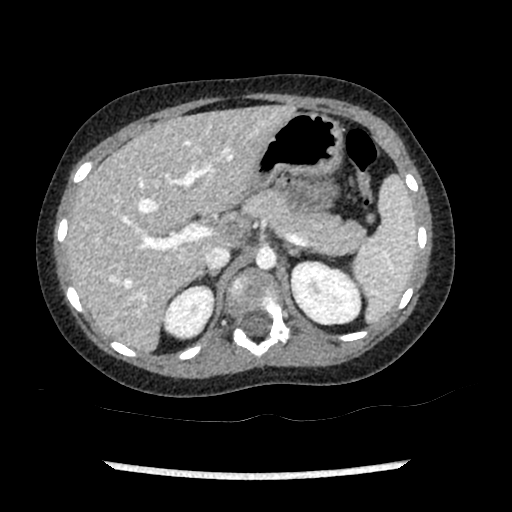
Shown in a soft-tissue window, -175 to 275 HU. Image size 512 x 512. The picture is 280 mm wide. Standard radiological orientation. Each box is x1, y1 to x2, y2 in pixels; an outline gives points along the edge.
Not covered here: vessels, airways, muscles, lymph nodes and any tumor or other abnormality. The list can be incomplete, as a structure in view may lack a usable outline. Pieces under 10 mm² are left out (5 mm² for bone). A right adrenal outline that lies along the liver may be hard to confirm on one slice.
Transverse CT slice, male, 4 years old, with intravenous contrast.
Outlined structures:
| Structure | Location |
|---|---|
| Liver | outline [268, 105, 290, 105, 296, 109, 273, 130, 253, 164, 251, 193, 238, 206, 242, 216, 251, 218, 249, 239, 240, 247, 218, 246, 204, 254, 205, 270, 167, 301, 154, 349, 143, 352, 116, 341, 91, 317, 68, 264, 68, 222, 80, 184, 109, 156, 157, 124, 195, 114]; 93.6 cm² |
| Right kidney | x1=163 y1=285 x2=214 y2=339; 6.1 cm² |
| Pancreas | outline [268, 189, 277, 190, 286, 202, 299, 212, 326, 212, 333, 216, 338, 215, 343, 222, 347, 220, 356, 222, 366, 231, 364, 241, 354, 253, 348, 252, 343, 255, 319, 253, 302, 236, 293, 232, 280, 235, 263, 218, 241, 213, 240, 206, 245, 200]; 11.7 cm² |
| Spinal canal | x1=244 y1=312 x2=272 y2=335 |
| Stomach | outline [304, 111, 331, 117, 341, 126, 343, 153, 340, 166, 324, 179, 281, 174, 276, 176, 268, 187, 254, 189, 255, 165, 272, 134, 291, 116]; 14.6 cm² |
| Small intestine | x1=275 y1=175 x2=340 y2=211; 5.5 cm² |
| Left kidney | outline [305, 261, 320, 262, 347, 273, 353, 279, 359, 288, 361, 298, 359, 311, 354, 319, 341, 324, 323, 324, 306, 315, 294, 298, 291, 288, 292, 270, 296, 265]; 10.5 cm² |
| Large intestine | outline [352, 127, 364, 128, 369, 133, 378, 149, 377, 162, 369, 170, 369, 182, 373, 193, 373, 203, 365, 209, 361, 205, 357, 172, 345, 152, 346, 132]; 4.9 cm² |
| Spleen | outline [395, 173, 403, 181, 413, 211, 414, 261, 409, 280, 393, 305, 380, 319, 367, 323, 368, 301, 355, 275, 353, 262, 364, 243, 381, 224, 380, 190, 386, 178]; 17.0 cm² |
| Bones | x1=57 y1=219 x2=67 y2=241; x1=67 y1=287 x2=82 y2=311; x1=73 y1=162 x2=91 y2=182; x1=111 y1=341 x2=135 y2=356; x1=179 y1=346 x2=200 y2=359; outline [270, 295, 274, 299, 274, 302, 281, 309, 282, 321, 288, 329, 288, 337, 284, 342, 279, 339, 258, 356, 252, 353, 247, 348, 238, 345, 234, 340, 234, 332, 236, 329, 240, 329, 245, 334, 245, 336, 256, 345, 259, 345, 270, 337, 273, 318, 265, 306, 262, 304, 264, 298]; x1=341 y1=331 x2=366 y2=341; x1=399 y1=288 x2=412 y2=308; x1=405 y1=174 x2=417 y2=191; x1=417 y1=227 x2=426 y2=248 |
| Skin surface | outline [272, 74, 307, 74, 345, 80, 377, 94, 401, 116, 436, 170, 449, 203, 455, 255, 447, 297, 429, 326, 402, 355, 383, 369, 355, 381, 333, 385, 261, 385, 199, 397, 156, 395, 123, 385, 90, 364, 66, 340, 52, 318, 41, 290, 36, 263, 36, 233, 42, 203, 58, 163, 79, 128, 99, 109, 120, 96, 174, 82] |